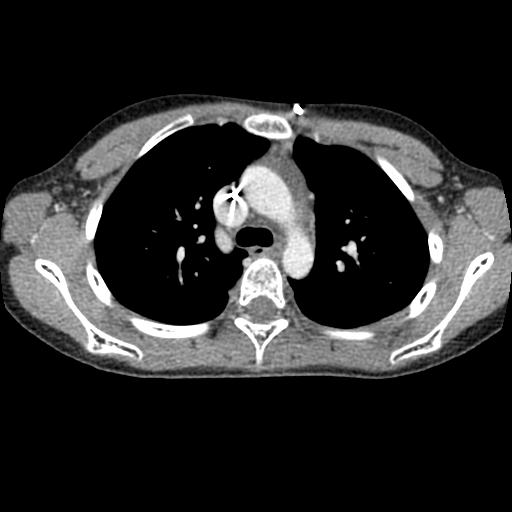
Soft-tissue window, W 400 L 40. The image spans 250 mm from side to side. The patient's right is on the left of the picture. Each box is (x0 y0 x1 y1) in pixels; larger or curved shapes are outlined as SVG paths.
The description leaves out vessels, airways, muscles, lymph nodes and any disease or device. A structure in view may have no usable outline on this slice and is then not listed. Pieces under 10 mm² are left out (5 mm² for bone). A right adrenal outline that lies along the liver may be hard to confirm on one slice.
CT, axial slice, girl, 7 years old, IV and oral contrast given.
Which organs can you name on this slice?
Right lung, vertebral canal, esophagus and left lung.
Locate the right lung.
Outline M228 122L269 142L267 151L250 163L236 181L220 188L212 200L214 240L218 248L229 252L235 244L247 252L242 261L241 275L229 291L224 309L213 319L178 325L140 315L116 300L97 268L93 241L104 204L134 162L163 139L190 126Z.
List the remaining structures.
Vertebral canal: (247 297 275 322)
Esophagus: (247 247 275 259)
Left lung: outline M300 137L360 152L389 178L410 205L427 236L429 262L419 290L401 309L375 321L344 328L319 323L305 315L298 306L290 280H301L310 273L316 251L315 194L293 157L294 142Z with a hole M351 239L358 247L357 263L341 249Z
Bone: outline M38 259L48 260L60 269L66 281L73 303L93 326L113 338L136 345L141 351V357L136 360H131L120 353L90 351L87 348L89 339L85 327L67 304L61 292L36 269L35 262Z; (85 205 101 240); outline M90 264L91 267L99 274L109 292L108 304L104 303L97 297L89 284L87 279V268Z; outline M135 319L172 326L203 325L205 327L201 332L195 335L179 338H167L143 332L135 324Z; outline M186 113L193 119V123L191 125L173 131L159 140L148 150L140 154V151L146 142L162 128V124L164 122L170 118L176 121L183 114Z; outline M237 318H242L253 324L267 325L280 319H284L287 322V325L274 335L264 346V358L260 363H257L253 358L254 343L248 335L236 325L234 321Z; (239 258 285 307); (245 114 291 138); (342 332 366 338); outline M380 160H383L391 165L401 175L413 194L412 198L407 197L402 192L382 168L379 161Z; outline M486 252H490L494 259L489 268L473 283L467 295L446 324L441 333L438 348L430 353L414 354L405 359H397L392 362L390 357L393 352L424 337L446 316L454 306L460 293L467 268L476 257Z; outline M431 282L435 286V290L431 299L418 315L413 317L410 316L411 304L413 300L421 289Z; (428 233 442 262)
Body surface (skin): outline M181 93L276 102H342L377 106L417 122L458 157L490 173L499 183L510 208V302L496 331L481 344L449 361L416 373L382 379L326 376L132 377L103 371L72 359L28 332L1 300V210L9 194L19 182L57 161L92 127L112 113L141 100Z